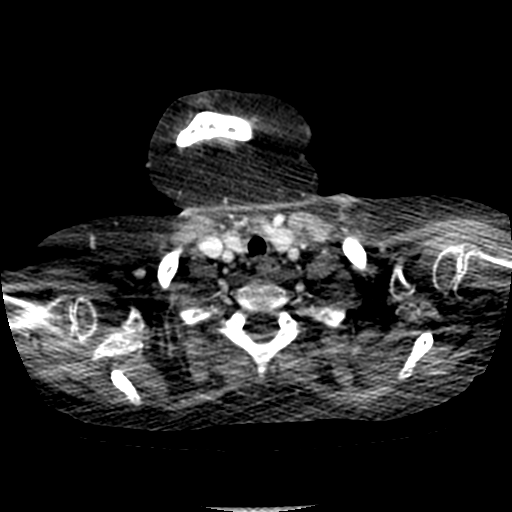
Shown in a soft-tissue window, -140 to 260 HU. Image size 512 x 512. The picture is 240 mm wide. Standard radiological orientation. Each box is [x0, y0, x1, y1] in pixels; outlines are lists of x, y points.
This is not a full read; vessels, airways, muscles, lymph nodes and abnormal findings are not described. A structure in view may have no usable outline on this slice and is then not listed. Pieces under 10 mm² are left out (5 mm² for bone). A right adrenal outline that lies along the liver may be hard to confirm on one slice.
Axial CT, boy aged 4, with intravenous contrast.
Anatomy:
Spinal canal: [246, 313, 277, 341]
Esophagus: [256, 259, 282, 274]
Bones: outline 75,294 86,296 94,309 95,327 84,339 62,337 43,324 19,329 12,327 12,324 27,309 14,301 6,299 7,296 46,308 52,302 55,302 57,305 60,304 65,297; outline 133,312 136,312 141,317 143,327 147,332 147,338 142,341 142,346 139,349 134,349 125,353 115,353 112,355 103,355 100,357 95,357 95,350 105,340 113,334 120,334 124,331 124,325; [111, 370, 138, 401]; [158, 253, 178, 287]; [176, 112, 250, 146]; [182, 306, 213, 323]; outline 282,312 285,312 295,322 297,332 294,338 280,348 264,364 264,369 260,371 260,365 251,354 231,340 222,330 226,326 226,322 234,314 240,313 244,318 241,331 254,343 267,344 279,334 279,318; [237, 282, 287, 311]; [315, 308, 343, 325]; [343, 238, 365, 267]; [389, 269, 414, 296]; outline 425,333 429,333 431,335 432,343 430,348 415,362 411,368 411,373 405,377 401,377 400,373 410,356 417,339 422,334; outline 460,245 463,246 464,254 470,251 477,253 481,252 494,258 500,258 509,261 510,267 484,259 477,254 471,255 466,260 465,272 454,282 451,290 453,296 446,297 443,292 437,289 437,284 432,276 432,270 437,264 439,255 445,248 449,246
Skin surface: outline 215,89 269,94 292,105 308,125 309,154 318,178 332,192 368,197 457,196 485,204 510,218 510,302 487,362 465,389 434,407 391,420 328,419 239,424 188,431 147,431 95,425 59,411 46,400 22,359 1,304 1,247 26,250 55,232 80,222 158,210 163,204 162,198 147,169 148,149 154,130 175,101 189,94